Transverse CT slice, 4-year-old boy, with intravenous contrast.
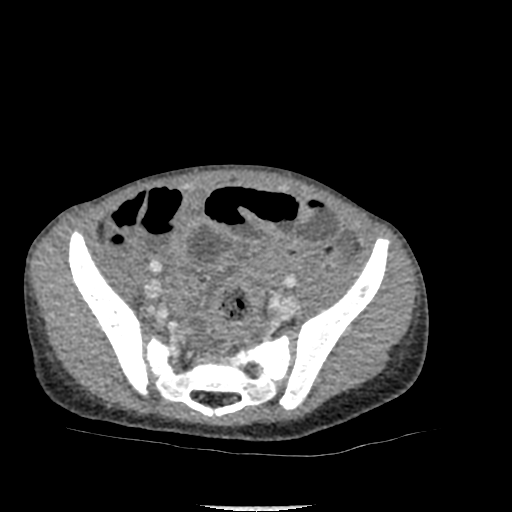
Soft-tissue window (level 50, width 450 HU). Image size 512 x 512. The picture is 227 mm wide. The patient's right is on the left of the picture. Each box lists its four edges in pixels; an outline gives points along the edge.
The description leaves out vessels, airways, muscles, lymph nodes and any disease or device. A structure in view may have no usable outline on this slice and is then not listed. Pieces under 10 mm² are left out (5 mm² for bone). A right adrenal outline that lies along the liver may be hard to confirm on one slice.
Outlined structures:
| Structure | Location |
|---|---|
| Large intestine | outline (158, 184) (179, 186) (186, 192) (186, 218) (177, 256) (163, 260) (117, 258) (110, 255) (104, 246) (104, 232) (112, 209) (132, 192); outline (286, 243) (308, 246) (330, 244) (337, 248) (339, 254) (334, 259) (322, 255) (308, 255) (286, 262) (271, 279) (255, 326) (236, 337) (213, 336) (208, 330) (207, 316) (210, 300) (216, 290) (252, 256) (277, 244); 19.7 cm² |
| Small intestine | outline (211, 183) (241, 183) (315, 196) (338, 212) (352, 235) (353, 251) (344, 254) (334, 243) (278, 242) (253, 253) (210, 295) (205, 316) (207, 338) (197, 343) (188, 338) (172, 317) (166, 289) (170, 271) (180, 252) (189, 214) (190, 190); 26.6 cm² |
| Bones | outline (74, 233) (82, 236) (99, 273) (137, 319) (143, 352) (152, 339) (169, 348) (167, 362) (175, 374) (184, 374) (203, 364) (228, 365) (241, 352) (266, 341) (286, 337) (290, 362) (285, 375) (275, 382) (272, 396) (233, 412) (206, 415) (183, 402) (166, 398) (156, 384) (157, 376) (148, 365) (146, 390) (142, 393) (136, 389) (74, 282) (69, 263) (70, 239) with a hole (248, 361) (255, 361) (262, 368) (254, 380) (239, 369) with a hole (194, 389) (235, 391) (241, 399) (213, 410) (190, 397); outline (379, 239) (388, 243) (385, 270) (379, 287) (340, 335) (303, 399) (291, 409) (284, 407) (281, 399) (294, 364) (297, 339) (302, 326) (347, 293) (365, 267) |
| Skin surface | outline (204, 165) (264, 166) (306, 176) (355, 202) (399, 232) (421, 272) (428, 313) (423, 363) (416, 378) (403, 392) (333, 427) (298, 439) (267, 443) (206, 439) (115, 425) (79, 416) (48, 396) (34, 369) (24, 310) (24, 267) (35, 239) (52, 220) (75, 205) (176, 170) |